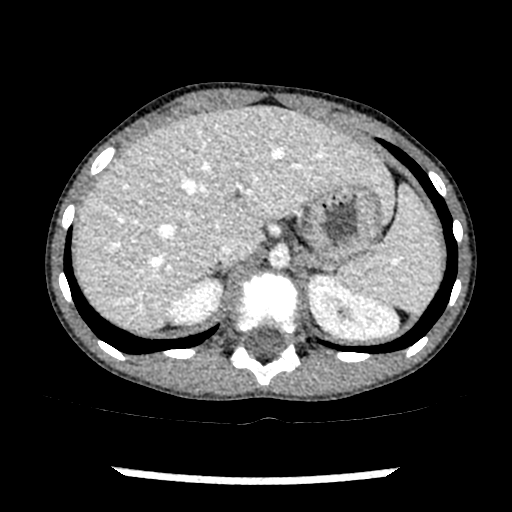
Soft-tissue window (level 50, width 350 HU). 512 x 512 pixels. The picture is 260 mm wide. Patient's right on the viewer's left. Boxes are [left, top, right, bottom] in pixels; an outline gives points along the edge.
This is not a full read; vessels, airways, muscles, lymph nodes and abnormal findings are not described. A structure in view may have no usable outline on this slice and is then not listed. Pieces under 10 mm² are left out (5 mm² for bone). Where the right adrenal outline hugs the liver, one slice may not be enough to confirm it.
Axial CT, male aged 9, contrast-enhanced.
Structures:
- Spinal canal: outline 261,326 275,328 282,333 284,337 284,344 279,351 272,354 261,354 255,352 249,347 247,342 247,337 249,333 252,330
- Right lung: outline 67,248 71,261 71,271 81,295 87,305 108,324 144,340 179,340 208,331 211,331 211,333 200,343 188,347 170,347 168,349 158,349 145,353 128,353 111,345 101,339 92,330 74,302 70,284 64,272 64,254
- Left lung: outline 388,146 404,152 425,173 436,192 443,199 451,217 451,233 457,247 457,270 449,292 449,298 441,314 424,335 410,345 400,349 373,352 357,349 389,344 409,332 420,321 436,297 448,267 448,246 444,236 442,220 418,178
- Liver: outline 253,105 272,105 309,116 376,156 387,168 394,185 394,208 389,221 383,224 380,198 369,187 359,184 333,187 307,199 283,217 266,221 262,225 266,238 262,242 229,239 222,243 217,251 217,261 169,304 164,325 138,331 122,327 105,317 87,297 77,267 78,220 90,192 132,146 155,130 191,116
- Spleen: outline 401,183 415,193 426,209 437,232 442,256 439,284 419,312 408,311 354,289 337,274 343,264 367,253 387,235 396,218 397,191
- Stomach: outline 344,186 360,186 375,193 380,204 380,231 377,237 360,251 341,259 326,259 318,255 308,241 307,219 312,205 319,197
- Right adrenal gland: [212, 265, 227, 274]
- Left adrenal gland: [301, 247, 332, 270]
- Right kidney: outline 209,278 217,279 222,286 221,301 215,311 206,319 193,325 180,326 169,323 167,320 167,313 175,299 196,282
- Left kidney: outline 314,274 328,275 358,294 387,304 397,314 399,323 396,330 386,337 370,340 348,340 323,330 315,321 308,302 308,283
- Skeleton: [59, 275, 70, 299]; [62, 206, 73, 226]; [92, 148, 113, 173]; [99, 342, 122, 359]; [166, 350, 193, 359]; outline 290,346 295,352 299,362 298,364 290,371 282,371 277,373 266,384 260,383 252,371 244,367 237,367 232,361 234,353 239,348 242,348 251,358 262,365 266,365 277,360 282,355 282,353; outline 264,274 272,274 287,279 295,290 296,301 291,315 293,327 291,331 285,330 280,322 270,316 263,317 248,329 240,327 240,322 244,317 242,310 244,304 244,284 253,277; [338, 352, 366, 361]; [407, 338, 426, 355]; [430, 173, 445, 194]; [450, 281, 460, 303]; [453, 221, 461, 239]
- Outer skin contour: outline 206,82 291,86 355,100 393,120 445,168 469,216 475,248 475,273 471,295 461,319 442,347 422,366 380,387 335,400 199,400 171,395 124,379 94,361 70,336 53,307 46,279 48,233 62,191 87,153 132,113 167,92